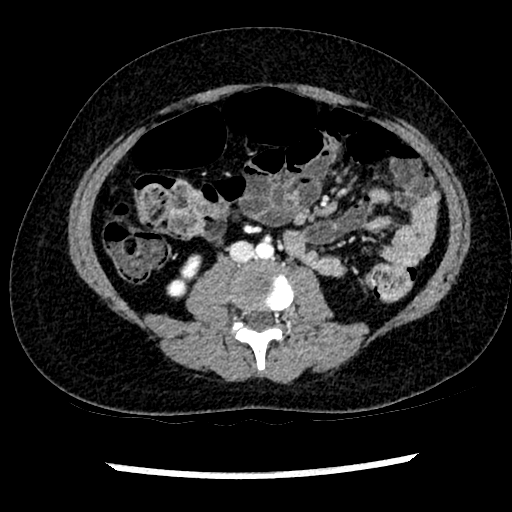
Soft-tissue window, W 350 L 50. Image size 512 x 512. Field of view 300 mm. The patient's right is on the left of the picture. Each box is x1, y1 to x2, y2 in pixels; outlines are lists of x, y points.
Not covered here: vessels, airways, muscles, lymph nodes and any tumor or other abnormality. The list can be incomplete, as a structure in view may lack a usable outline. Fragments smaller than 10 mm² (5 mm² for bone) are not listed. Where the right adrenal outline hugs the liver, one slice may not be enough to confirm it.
Axial CT image, girl, 6 years old, with intravenous contrast.
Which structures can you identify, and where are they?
| Structure | Location |
|---|---|
| Large intestine | outline [149, 173, 170, 174, 196, 187, 202, 182, 241, 174, 245, 188, 231, 209, 221, 247, 203, 239, 171, 237, 169, 261, 158, 271, 152, 271, 142, 284, 135, 285, 116, 272, 102, 248, 101, 231, 108, 209, 117, 202, 129, 201, 134, 181, 141, 174]; outline [276, 85, 303, 94, 315, 104, 315, 125, 298, 141, 283, 146, 256, 143, 247, 137, 244, 127, 239, 136, 228, 125, 227, 147, 222, 157, 207, 168, 162, 170, 134, 165, 131, 158, 133, 142, 162, 120, 199, 104, 215, 104, 221, 110, 223, 102, 230, 96, 239, 94, 241, 97, 249, 90]; outline [380, 262, 399, 266, 414, 266, 419, 271, 419, 279, 416, 284, 404, 295, 387, 304, 380, 304, 375, 301, 365, 280, 368, 270]; 71.9 cm² |
| Right kidney | outline [193, 254, 198, 254, 200, 256, 200, 263, 192, 278, 187, 282, 185, 293, 178, 296, 169, 294, 167, 291, 168, 284, 172, 280, 176, 280, 182, 275, 182, 268, 185, 262]; 2.3 cm² |
| Small intestine | outline [325, 105, 348, 108, 379, 122, 410, 144, 431, 168, 442, 200, 433, 240, 421, 262, 394, 263, 380, 256, 382, 247, 394, 234, 392, 227, 374, 233, 365, 229, 353, 230, 323, 246, 314, 245, 318, 254, 339, 258, 347, 269, 341, 276, 317, 273, 284, 249, 282, 234, 285, 230, 305, 228, 320, 219, 338, 216, 372, 188, 391, 190, 391, 172, 385, 161, 359, 165, 339, 151, 325, 173, 316, 200, 284, 226, 267, 226, 240, 212, 238, 203, 248, 183, 242, 170, 247, 159, 259, 150, 286, 148, 305, 139, 317, 125, 319, 108]; 64.1 cm² |
| Bones | outline [237, 322, 240, 322, 243, 327, 258, 333, 273, 328, 278, 328, 281, 330, 282, 336, 280, 339, 273, 338, 267, 343, 264, 357, 265, 363, 263, 369, 258, 369, 256, 357, 252, 347, 247, 342, 240, 341, 235, 337, 237, 330, 235, 330, 233, 326]; outline [281, 275, 287, 281, 293, 292, 293, 297, 287, 307, 275, 310, 267, 304, 266, 300, 274, 290, 274, 282, 276, 278] |
| Skin surface | outline [249, 26, 312, 30, 365, 44, 410, 68, 448, 104, 484, 154, 510, 213, 510, 298, 501, 322, 480, 355, 458, 374, 420, 395, 371, 411, 315, 414, 246, 409, 177, 417, 143, 417, 79, 401, 54, 385, 36, 368, 24, 351, 12, 320, 10, 265, 18, 230, 30, 200, 76, 115, 97, 88, 116, 71, 139, 56, 175, 40, 213, 30] |